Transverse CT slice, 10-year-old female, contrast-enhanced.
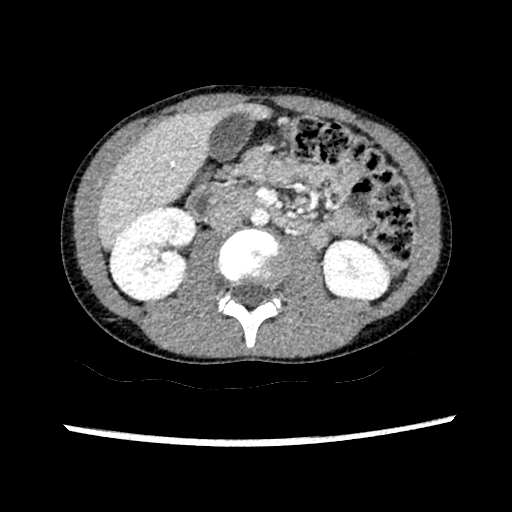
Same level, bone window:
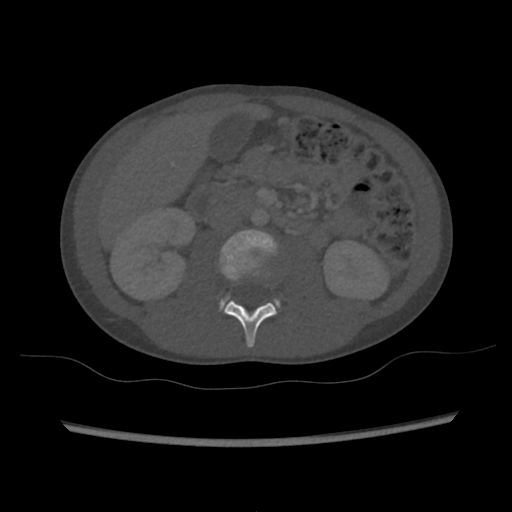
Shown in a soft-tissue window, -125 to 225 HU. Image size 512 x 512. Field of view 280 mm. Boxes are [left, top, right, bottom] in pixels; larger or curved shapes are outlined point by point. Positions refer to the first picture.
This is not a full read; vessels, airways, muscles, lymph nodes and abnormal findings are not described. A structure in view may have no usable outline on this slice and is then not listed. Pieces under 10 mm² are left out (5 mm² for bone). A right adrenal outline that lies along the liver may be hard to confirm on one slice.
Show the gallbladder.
At [207, 110, 257, 161].
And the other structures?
Liver: outline 245,103 261,105 272,112 267,117 260,117 248,109 235,109 220,116 207,130 205,157 181,192 171,201 135,216 116,234 109,248 104,249 96,229 98,207 104,188 122,157 151,129 171,116
Duodenum: outline 209,182 226,184 242,195 249,196 258,202 275,208 287,218 287,223 282,227 275,225 270,212 262,207 253,207 249,213 244,214 230,205 220,207 202,221 197,220 187,210 185,204 194,189
Small intestine: outline 258,141 271,142 290,158 327,168 335,170 348,160 358,166 373,182 373,224 369,230 360,238 331,237 322,249 317,250 304,235 294,232 288,223 290,218 316,222 326,217 336,204 328,187 301,181 267,185 240,176 216,177 223,164 237,161 249,146
Large intestine: [192, 163, 215, 185]; outline 297,114 342,122 355,134 370,139 383,151 386,162 396,166 407,182 417,207 418,237 409,266 403,274 394,277 389,265 366,237 376,222 373,212 375,183 371,176 351,159 329,167 293,157 278,148 278,132 287,120
Right kidney: outline 163,206 179,208 188,213 194,219 196,229 192,239 185,245 162,245 165,251 179,253 185,262 179,285 162,298 141,301 125,293 112,278 110,253 116,238 130,223 146,212
Left kidney: outline 344,239 367,246 386,264 389,270 389,283 378,297 369,300 355,299 334,293 328,288 323,274 324,254 333,242
Bones: [219, 229, 277, 280]; outline 228,295 230,300 233,300 241,305 249,313 251,313 259,306 268,302 273,303 273,300 275,298 279,300 280,305 276,308 277,313 275,315 267,317 260,323 255,333 255,340 251,347 248,347 246,344 246,335 240,322 235,317 224,313 224,311 220,310 219,308 220,300
Skin surface: outline 220,84 291,86 336,96 388,121 424,153 437,173 447,199 451,251 436,293 403,328 373,345 322,361 195,364 164,359 134,349 108,334 85,311 68,282 60,241 64,201 76,170 91,148 130,114 180,92